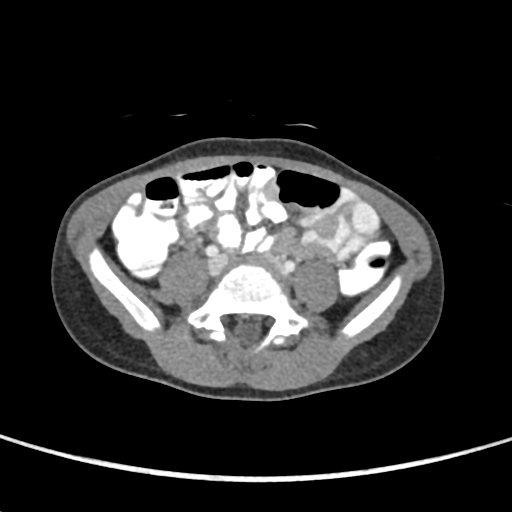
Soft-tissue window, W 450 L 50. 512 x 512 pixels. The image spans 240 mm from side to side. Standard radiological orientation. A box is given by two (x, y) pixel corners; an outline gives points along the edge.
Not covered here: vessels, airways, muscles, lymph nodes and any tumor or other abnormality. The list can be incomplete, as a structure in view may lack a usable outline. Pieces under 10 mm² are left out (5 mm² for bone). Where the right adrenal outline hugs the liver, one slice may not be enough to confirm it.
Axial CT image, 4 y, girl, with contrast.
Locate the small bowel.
Outline (240, 160) (310, 172) (344, 184) (374, 208) (381, 224) (344, 266) (319, 258) (305, 260) (290, 255) (239, 253) (222, 249) (212, 242) (197, 251) (188, 250) (187, 240) (178, 223) (182, 188) (177, 175); area 35.0 cm².
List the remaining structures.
- Large bowel: outline (159, 176) (171, 176) (179, 185) (181, 195) (176, 215) (179, 237) (167, 251) (162, 270) (156, 275) (141, 279) (130, 274) (121, 262) (114, 244) (112, 222) (121, 205) (133, 192); outline (380, 230) (385, 233) (391, 246) (389, 264) (385, 274) (376, 284) (365, 291) (352, 296) (341, 295) (338, 291) (336, 270) (339, 268) (347, 268) (373, 235); area 16.2 cm²
- Bone: outline (96, 249) (117, 278) (155, 316) (159, 324) (157, 327) (148, 330) (140, 325) (126, 307) (94, 275) (90, 264) (90, 255); outline (240, 265) (261, 267) (268, 272) (289, 306) (305, 319) (307, 324) (296, 334) (282, 336) (283, 341) (280, 343) (275, 343) (272, 339) (260, 347) (275, 322) (271, 315) (246, 312) (222, 314) (219, 317) (223, 327) (222, 340) (210, 336) (212, 329) (196, 327) (190, 323) (190, 314) (208, 300) (231, 270); outline (396, 277) (399, 277) (400, 279) (399, 287) (393, 299) (384, 310) (366, 327) (357, 333) (351, 336) (344, 333) (343, 329) (377, 298)
- Body surface (skin): outline (214, 137) (275, 137) (305, 142) (389, 188) (424, 217) (439, 246) (443, 302) (433, 333) (411, 360) (384, 377) (356, 386) (292, 399) (246, 401) (195, 395) (123, 373) (99, 362) (75, 342) (60, 319) (51, 285) (54, 245) (68, 208) (83, 192) (110, 176) (189, 142)